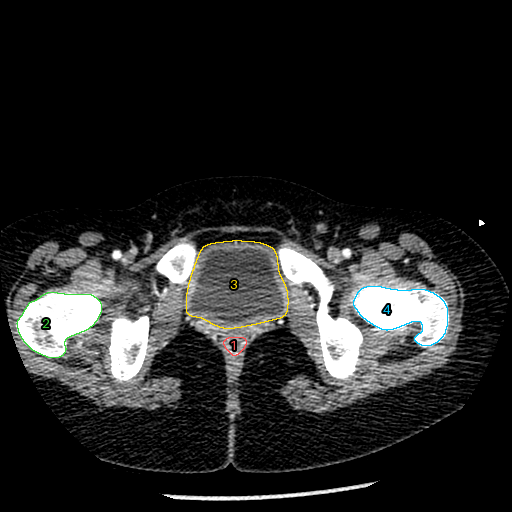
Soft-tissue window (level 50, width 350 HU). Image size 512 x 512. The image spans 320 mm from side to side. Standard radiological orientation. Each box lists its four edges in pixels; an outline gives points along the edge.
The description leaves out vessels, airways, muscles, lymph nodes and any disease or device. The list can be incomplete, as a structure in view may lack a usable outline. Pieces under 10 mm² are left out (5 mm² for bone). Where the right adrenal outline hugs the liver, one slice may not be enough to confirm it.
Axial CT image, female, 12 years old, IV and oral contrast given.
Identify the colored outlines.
1: rectum
2: right proximal femur
3: urinary bladder
4: left proximal femur
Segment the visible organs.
Right proximal femur: outline (47, 292) (91, 294) (101, 303) (101, 312) (94, 324) (68, 337) (64, 342) (65, 352) (59, 357) (47, 357) (32, 350) (21, 338) (16, 323) (28, 303). Urinary bladder: outline (232, 240) (260, 242) (274, 249) (278, 270) (287, 290) (285, 315) (256, 324) (223, 328) (186, 312) (188, 283) (200, 250) (210, 243). The rectum is at left=223, top=337, right=246, bottom=355. Left proximal femur: outline (366, 286) (381, 286) (398, 290) (425, 289) (433, 292) (444, 301) (447, 307) (445, 333) (437, 342) (431, 345) (421, 345) (414, 340) (414, 337) (422, 330) (419, 321) (412, 321) (387, 330) (373, 325) (363, 318) (353, 305) (357, 292). Other bones: left=109, top=316, right=149, bottom=380; left=157, top=244, right=195, bottom=283; outline (283, 248) (300, 253) (321, 270) (328, 285) (333, 288) (326, 304) (328, 315) (334, 320) (345, 319) (362, 336) (355, 369) (345, 378) (333, 376) (326, 369) (323, 360) (316, 321) (321, 301) (320, 293) (311, 282) (294, 283) (285, 275) (279, 257) (279, 251). The skin surface is at outline (238, 175) (288, 180) (349, 204) (427, 212) (460, 228) (488, 254) (509, 288) (509, 298) (487, 363) (475, 386) (454, 413) (371, 455) (291, 473) (247, 473) (223, 469) (211, 473) (176, 474) (130, 469) (102, 459) (72, 433) (36, 386) (16, 345) (1, 297) (1, 230) (37, 212) (61, 208) (126, 208) (183, 182).